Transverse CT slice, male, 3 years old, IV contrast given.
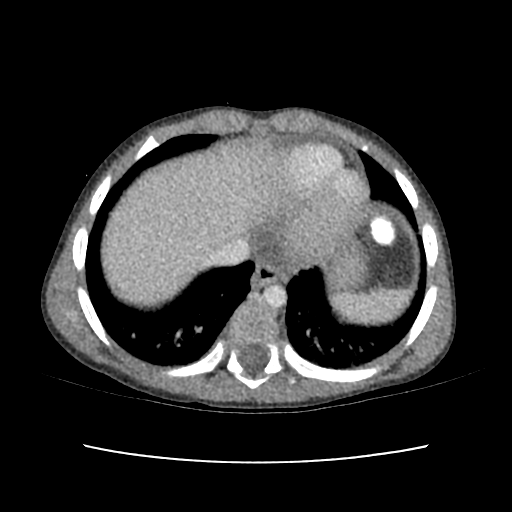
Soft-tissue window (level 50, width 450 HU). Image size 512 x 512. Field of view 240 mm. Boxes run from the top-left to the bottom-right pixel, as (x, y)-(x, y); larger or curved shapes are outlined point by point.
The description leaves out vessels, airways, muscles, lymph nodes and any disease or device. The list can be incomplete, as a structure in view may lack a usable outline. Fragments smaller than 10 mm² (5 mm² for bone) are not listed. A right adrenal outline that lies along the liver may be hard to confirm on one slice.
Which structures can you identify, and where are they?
Right lung: outline (189, 134) (205, 134) (214, 139) (206, 146) (164, 158) (140, 171) (108, 211) (98, 248) (105, 285) (120, 304) (139, 312) (154, 313) (170, 305) (207, 272) (245, 262) (252, 263) (253, 271) (245, 297) (199, 357) (185, 363) (152, 363) (125, 349) (104, 327) (88, 290) (86, 252) (98, 212) (112, 188) (149, 152) (172, 138)
Liver: outline (234, 137) (267, 140) (273, 176) (281, 190) (300, 207) (327, 200) (350, 212) (364, 210) (364, 217) (320, 261) (284, 267) (279, 258) (278, 232) (267, 225) (248, 237) (233, 239) (220, 247) (175, 295) (162, 303) (138, 306) (118, 298) (104, 274) (101, 242) (119, 199) (154, 166)
Vertebral canal: (237, 342)-(269, 371)
Esophagus: (250, 264)-(279, 289)
Heart: outline (297, 133) (332, 134) (355, 150) (369, 191) (368, 200) (362, 207) (346, 209) (325, 198) (301, 205) (285, 191) (274, 170) (269, 144) (280, 136)
Left lung: outline (304, 272) (316, 272) (320, 276) (325, 306) (342, 327) (392, 327) (412, 305) (421, 282) (421, 302) (407, 331) (385, 351) (344, 364) (324, 364) (315, 358) (301, 355) (288, 336) (287, 288) (294, 277) with a hole (308, 327) (317, 336) (319, 348) (305, 335); outline (362, 153) (366, 154) (374, 160) (397, 183) (410, 206) (413, 218) (412, 222) (406, 214) (396, 205) (373, 194) (370, 181) (366, 173) (366, 168) (362, 160)
Stomach: (325, 233)-(368, 293)
Spleen: (331, 288)-(409, 323)
Large bowel: (369, 213)-(397, 246)
Bone: (72, 228)-(87, 269); outline (79, 288) (81, 288) (86, 293) (103, 329) (103, 332) (108, 342) (107, 344) (96, 334) (88, 322) (79, 302); (89, 176)-(110, 214); (136, 136)-(158, 158); outline (219, 342) (222, 344) (223, 351) (220, 359) (211, 370) (186, 376) (176, 376) (170, 375) (168, 373) (172, 370) (197, 363) (208, 355); outline (233, 351) (238, 363) (242, 368) (240, 373) (241, 376) (251, 380) (257, 380) (262, 378) (266, 378) (266, 380) (256, 387) (251, 388) (238, 379) (235, 374) (232, 371) (230, 371) (227, 367); (264, 344)-(281, 374); outline (286, 345) (289, 345) (302, 359) (322, 368) (333, 370) (361, 370) (375, 368) (376, 371) (368, 377) (353, 382) (328, 381) (307, 377) (299, 373) (286, 359) (284, 355) (284, 349); (395, 170)-(418, 207); outline (432, 286) (436, 288) (436, 299) (432, 311) (421, 331) (411, 343) (407, 344) (410, 331) (421, 309) (426, 293); (422, 224)-(438, 266)
Body surface (skin): outline (214, 106) (253, 110) (290, 107) (319, 110) (367, 128) (404, 160) (438, 212) (452, 265) (455, 293) (453, 337) (445, 354) (431, 370) (407, 383) (318, 405) (286, 409) (227, 409) (171, 401) (137, 391) (83, 364) (59, 344) (44, 319) (42, 288) (60, 236) (86, 184) (102, 162) (141, 128) (181, 112)